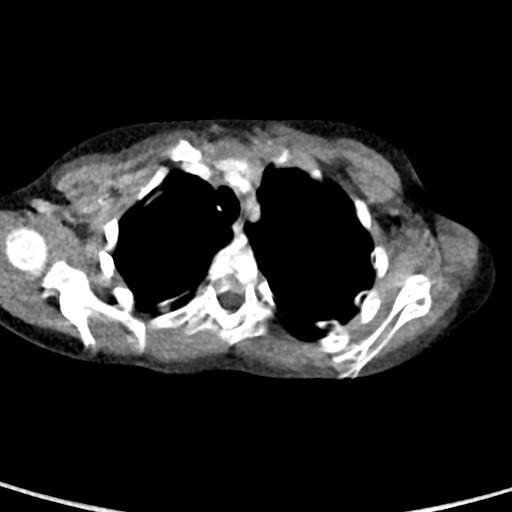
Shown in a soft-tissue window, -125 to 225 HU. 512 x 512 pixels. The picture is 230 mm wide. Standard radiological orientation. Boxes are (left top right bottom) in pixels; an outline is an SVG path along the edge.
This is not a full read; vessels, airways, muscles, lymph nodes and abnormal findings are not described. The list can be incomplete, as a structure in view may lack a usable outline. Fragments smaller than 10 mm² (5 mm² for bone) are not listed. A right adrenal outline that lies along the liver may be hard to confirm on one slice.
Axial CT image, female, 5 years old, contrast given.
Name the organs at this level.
Right lung, esophagus and left lung.
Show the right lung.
Outline M174 170L198 178L214 193L222 189L221 202L227 208L237 210V214L229 217V224L215 237L210 257L203 265V273L195 282L171 297L148 301L135 294L116 266L114 255L118 247L120 222L132 209H143L158 198L167 189Z.
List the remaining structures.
- Esophagus: (233 220 241 231)
- Left lung: outline M269 168L278 172L296 170L348 200L371 245L369 266L372 275L369 284L360 289L346 307L331 315L317 317L309 325L295 321L280 308L252 244L251 229H259L263 225L259 194L267 185L264 177Z
- Bones: outline M22 229L36 233L43 241L45 246V258L40 268L38 269L31 270L18 267L10 260L7 253L8 237L14 232Z; outline M60 261L82 272L91 293L107 306L123 311L125 308L118 300L114 290L118 287L125 288L131 293L132 301L127 313L144 326L142 346L135 332L125 322L93 309L86 317V324L94 342L87 344L84 342L77 326L62 313L60 291L55 287L48 288L43 285L44 279L52 267Z; (99 251 113 278); (104 219 117 249); outline M159 171L163 173L161 180L144 195L139 197L138 196L141 190L150 182Z; outline M240 235H243L246 241L239 251H249L255 263L256 274L250 281L253 284L256 302L261 308L269 311L264 318V332L253 337L247 335L231 343L218 331L206 329L188 334L187 319L169 326H158L153 323L155 319L179 310L202 296L209 286L213 288L219 306L228 315L240 309L246 302L247 285L237 277L238 271L233 268L231 272L215 279H212L210 272L217 256Z; (172 141 200 161); (259 282 272 303); (279 151 290 162); (313 169 320 177); (322 333 347 351); outline M417 275L424 276L429 282L428 294L430 304L428 310L422 315L407 320L396 329L391 334V338L378 349L375 355L359 368L358 374L355 377H343L342 373L344 370L358 361L362 351L359 349L352 357L340 361H335L334 358L345 354L354 346H358L368 339L390 315L405 281L409 277Z; (356 201 369 226); (362 292 379 322); (375 248 387 276)
- Skin surface: outline M206 115L349 117L373 124L386 132L401 147L425 186L440 201L470 216L483 231L495 266L493 287L483 306L452 335L408 364L384 375L351 383H290L235 375L169 377L65 357L2 329L1 192L28 182L68 149L100 131L139 120Z